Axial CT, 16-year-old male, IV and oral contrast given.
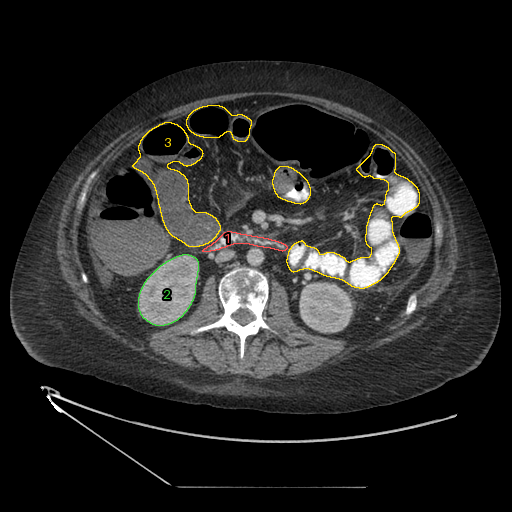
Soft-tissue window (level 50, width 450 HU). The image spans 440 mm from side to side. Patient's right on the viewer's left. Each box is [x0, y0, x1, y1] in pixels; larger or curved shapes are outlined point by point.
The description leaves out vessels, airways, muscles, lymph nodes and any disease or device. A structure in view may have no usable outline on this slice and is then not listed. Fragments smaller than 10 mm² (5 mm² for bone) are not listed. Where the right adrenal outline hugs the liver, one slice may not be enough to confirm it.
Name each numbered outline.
1: duodenum
2: right kidney
3: small intestine
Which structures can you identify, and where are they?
Spinal canal: outline 241,308 248,309 253,316 252,320 245,325 238,323 233,318 234,312
Duodenum: outline 227,231 268,238 285,244 287,248 282,251 248,243 234,243 219,249 202,251 204,248 210,245 224,232
Small intestine: outline 164,122 180,126 188,141 203,153 191,165 186,166 178,161 167,165 187,179 191,207 196,212 212,215 220,225 216,236 203,245 188,246 168,232 162,220 154,185 144,173 132,166 140,156 138,145 142,137; outline 207,105 219,105 224,107 232,115 242,114 249,118 251,120 251,125 247,139 245,141 237,141 233,139 229,131 219,137 203,137 191,132 186,125 188,115 193,110; outline 279,166 291,167 299,172 307,180 310,187 310,195 305,202 300,204 294,203 277,196 273,188 272,179 275,170; outline 375,144 382,144 395,153 394,171 411,181 419,192 416,207 401,217 391,218 392,231 399,247 394,263 380,280 364,288 351,286 341,279 308,268 291,271 286,262 288,251 301,240 316,248 320,254 334,252 349,262 370,255 371,248 365,241 366,225 373,205 384,203 388,183 369,175 364,177 356,168
Large intestine: outline 124,169 139,173 149,184 155,214 169,242 167,252 157,263 126,277 113,271 98,257 89,232 89,218 102,204 107,177; outline 296,101 319,106 364,128 370,136 366,154 350,167 319,180 312,179 295,165 268,158 252,138 254,119 262,110; outline 417,210 430,214 433,223 433,237 423,260 417,265 412,265 406,259 404,250 397,236 397,232 401,221 407,215
Right kidney: outline 182,254 191,255 198,261 193,300 177,320 164,325 152,324 140,314 138,308 140,290 146,279 160,265
Left kidney: outline 315,282 335,284 349,297 352,305 352,315 348,324 343,329 331,333 322,333 303,321 299,309 300,294 305,286
Skeleton: outline 243,267 258,270 266,275 268,293 261,316 264,318 267,327 260,326 255,334 250,334 246,337 243,357 240,357 240,337 229,331 225,326 191,332 216,322 223,315 224,308 218,292 220,281 226,274 with a hole 242,304 256,316 252,322 245,326 241,326 230,317 230,314; [406, 296, 415, 313]
Outer skin contour: outline 233,60 304,62 353,74 402,102 435,137 475,204 493,250 499,276 501,312 497,331 486,355 473,370 430,393 394,405 343,414 278,415 255,409 219,409 157,399 89,375 50,367 26,351 10,319 10,285 30,221 61,163 108,111 140,88 187,68